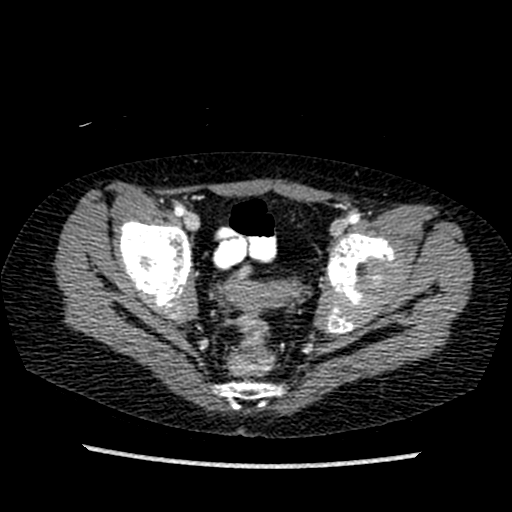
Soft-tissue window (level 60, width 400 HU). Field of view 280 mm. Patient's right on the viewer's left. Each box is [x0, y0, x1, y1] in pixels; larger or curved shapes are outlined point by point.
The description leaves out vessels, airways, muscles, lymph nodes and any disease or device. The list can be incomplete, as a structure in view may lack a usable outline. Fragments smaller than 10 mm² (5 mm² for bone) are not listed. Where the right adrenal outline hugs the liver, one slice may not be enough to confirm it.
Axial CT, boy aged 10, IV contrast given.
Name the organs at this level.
Small intestine, urinary bladder and rectum.
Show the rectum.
At [226, 313, 277, 377].
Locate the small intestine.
Outline 254,196 263,198 269,204 277,220 277,252 272,262 252,261 251,272 243,277 237,277 234,270 221,270 214,265 212,256 217,246 214,233 217,228 228,223 229,209 233,203.
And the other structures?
Urinary bladder: [222, 279, 302, 310]
Bones: outline 131,221 149,226 175,227 191,245 189,271 185,283 179,284 174,292 175,296 168,300 169,304 173,304 171,306 167,307 164,304 158,306 154,300 156,296 138,289 127,272 121,255 120,239 122,227; [217, 383, 282, 397]; outline 355,233 371,238 381,238 387,242 386,246 393,251 392,259 389,259 386,254 383,255 384,259 381,263 385,266 385,272 380,287 369,293 361,293 358,300 359,305 353,304 342,290 337,291 328,275 328,266 331,258 336,254 336,248 340,241; [328, 309, 354, 332]
Skin surface: outline 218,151 302,154 383,170 433,188 485,219 510,244 510,298 489,359 472,389 443,407 406,421 322,437 265,439 210,435 158,425 125,415 37,378 26,366 16,344 1,298 0,272 1,262 33,210 59,187 96,170 146,158